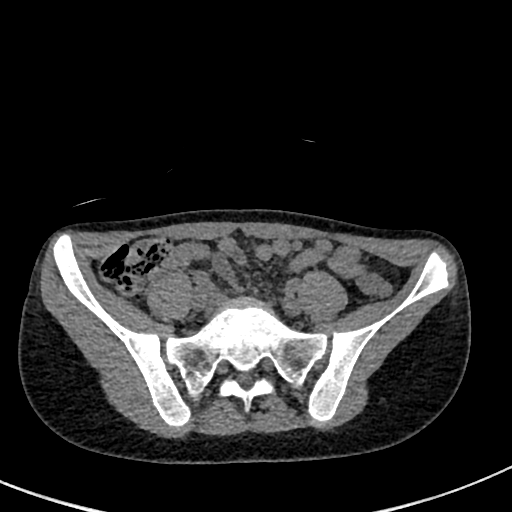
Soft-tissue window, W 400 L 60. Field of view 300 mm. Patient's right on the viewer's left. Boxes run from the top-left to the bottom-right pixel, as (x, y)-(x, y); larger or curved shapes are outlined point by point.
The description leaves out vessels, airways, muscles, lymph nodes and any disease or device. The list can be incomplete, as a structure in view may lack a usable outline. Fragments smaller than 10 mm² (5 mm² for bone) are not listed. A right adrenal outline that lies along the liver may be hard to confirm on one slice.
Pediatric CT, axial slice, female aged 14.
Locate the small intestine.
Outline (227, 235) (232, 236) (236, 240) (247, 257) (247, 262) (245, 265) (241, 266) (237, 264) (230, 255) (226, 256) (237, 275) (234, 279) (229, 281) (223, 279) (213, 269) (211, 263) (207, 259) (193, 259) (188, 267) (183, 267) (179, 264) (175, 248) (177, 243) (202, 242) (213, 250) (217, 246) (218, 240); outline (215, 288) (218, 288) (223, 293) (225, 298) (206, 317) (204, 313); outline (276, 238) (285, 238) (292, 243) (300, 240) (303, 244) (301, 251) (309, 248) (320, 238) (327, 239) (334, 251) (343, 245) (353, 245) (361, 252) (358, 263) (369, 269) (352, 278) (345, 278) (329, 268) (325, 264) (324, 259) (321, 258) (299, 272) (291, 273) (287, 270) (286, 266) (299, 253) (298, 251) (290, 251) (283, 257) (272, 254) (271, 258) (267, 261) (262, 261) (256, 254) (256, 249) (260, 245) (271, 244).
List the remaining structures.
Large intestine: outline (163, 236) (172, 241) (176, 263) (150, 286) (143, 298) (138, 301) (130, 301) (100, 281) (96, 274) (96, 267) (117, 245) (133, 243) (141, 238); (355, 272)-(393, 298)
Skeleton: outline (64, 235) (70, 239) (73, 255) (88, 289) (103, 310) (130, 331) (155, 334) (158, 337) (159, 353) (165, 370) (189, 410) (189, 417) (183, 424) (171, 425) (160, 415) (143, 374) (126, 345) (66, 285) (54, 257) (54, 245); outline (248, 307) (262, 309) (295, 332) (325, 335) (324, 352) (297, 385) (282, 376) (268, 355) (243, 370) (222, 358) (210, 379) (193, 395) (180, 368) (168, 359) (168, 338) (191, 337) (224, 310); outline (261, 380) (266, 381) (271, 386) (271, 391) (268, 393) (254, 395) (251, 399) (247, 399) (245, 401) (240, 396) (234, 394) (222, 395) (220, 392) (222, 385) (226, 381) (234, 381) (241, 389) (244, 391) (248, 391) (254, 386) (256, 382) (259, 382); (245, 402)-(250, 409); outline (434, 252) (446, 265) (448, 284) (413, 301) (384, 322) (357, 356) (332, 416) (326, 420) (313, 417) (309, 411) (310, 396) (330, 362) (334, 333) (370, 326) (392, 313) (412, 292) (428, 258)
Outer skin contour: outline (222, 208) (300, 212) (376, 228) (427, 230) (445, 238) (458, 253) (465, 271) (471, 339) (463, 377) (440, 414) (415, 435) (379, 451) (281, 463) (177, 465) (136, 461) (84, 449) (50, 429) (30, 405) (18, 367) (20, 317) (32, 268) (45, 241) (58, 229) (77, 222) (131, 220)